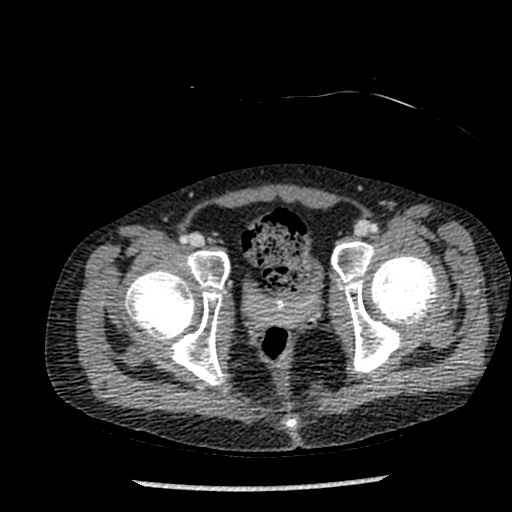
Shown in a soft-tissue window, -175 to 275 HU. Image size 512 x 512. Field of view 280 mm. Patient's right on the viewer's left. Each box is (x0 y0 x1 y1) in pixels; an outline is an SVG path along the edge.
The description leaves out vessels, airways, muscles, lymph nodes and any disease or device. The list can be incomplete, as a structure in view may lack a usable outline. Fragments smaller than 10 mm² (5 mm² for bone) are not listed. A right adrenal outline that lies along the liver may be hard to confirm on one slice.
CT, axial slice, 9 y, girl.
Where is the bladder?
At (269 295 289 314).
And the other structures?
Large bowel: outline M274 208H283L296 214L304 222L310 235L311 278L307 287L293 296L285 293H265L239 244L240 232L246 223Z
Rectum: (260 325 291 391)
Uterus with cervix: outline M314 260L322 267V281L319 305L309 321L299 326H289L281 323L257 324L246 317L243 310V287L246 281L267 298V307L271 313L282 315L290 310L292 300L303 294L312 283Z
Head of the right femur: outline M151 272H164L180 278L189 288L193 298V311L188 324L180 333L170 338L159 339L152 336L132 320L126 309L125 297L130 286Z
Head of the left femur: outline M404 256L416 257L425 261L430 266L436 283L435 296L429 309L420 320L413 323H398L390 320L380 312L372 296V283L377 270L385 262Z
Remaining bones: outline M203 292H215L221 295V304L216 319L215 349L219 368L223 375L221 376L222 380L214 385L201 379L185 366L177 363L172 357L174 351L171 348L172 345L184 336L197 331L202 322L204 311Z; (187 251 229 289); (331 241 374 282); outline M360 280H362V303L366 313L372 320L379 321L397 332L400 339L399 346L389 354L387 359L368 372L358 371L354 368L356 338L346 294V287L350 283Z; (436 291 440 296)
Body surface (skin): outline M278 163L323 166L395 184L459 206L488 229L510 264V298L491 355L465 401L435 419L364 441L279 453H237L183 445L100 421L67 403L48 376L45 334L54 288L73 250L99 228L184 186L232 170Z